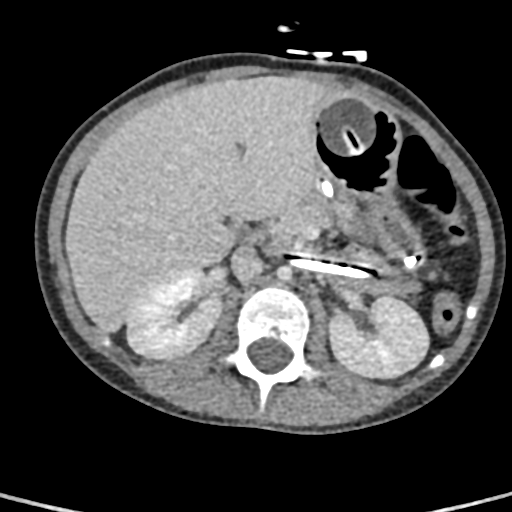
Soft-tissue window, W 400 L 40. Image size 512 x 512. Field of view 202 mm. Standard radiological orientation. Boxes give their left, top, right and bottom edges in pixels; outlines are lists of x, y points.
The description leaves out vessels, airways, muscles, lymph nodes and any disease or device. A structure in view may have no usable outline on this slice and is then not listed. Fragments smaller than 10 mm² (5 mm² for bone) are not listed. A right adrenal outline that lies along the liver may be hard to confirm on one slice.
CT, axial slice, 7-year-old female, with contrast.
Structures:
Spinal canal: outline (264, 338) (278, 340) (283, 343) (288, 349) (289, 353) (287, 361) (281, 368) (275, 371) (265, 371) (260, 369) (252, 359) (251, 350) (253, 345) (257, 341). Liver at outline (266, 76) (302, 79) (325, 88) (311, 115) (312, 181) (308, 190) (296, 202) (265, 217) (251, 220) (223, 217) (221, 222) (234, 232) (235, 240) (222, 259) (207, 265) (174, 265) (152, 275) (129, 296) (120, 326) (115, 331) (106, 331) (89, 317) (82, 306) (70, 274) (66, 250) (72, 200) (86, 167) (113, 133) (151, 106) (209, 84); 60.1 cm². The stomach is at outline (335, 92) (354, 94) (380, 106) (399, 125) (401, 136) (393, 169) (392, 192) (399, 208) (417, 230) (425, 251) (424, 262) (413, 271) (400, 268) (371, 239) (366, 221) (367, 203) (339, 184) (325, 170) (314, 151) (314, 112) (322, 99); 15.8 cm². Pancreas at outline (309, 193) (318, 194) (327, 202) (331, 213) (330, 225) (324, 226) (317, 223) (311, 223) (304, 226) (298, 234) (290, 238) (285, 238) (274, 233) (271, 227) (275, 219) (282, 212) (295, 205); 2.5 cm². Duodenum at outline (318, 172) (328, 177) (360, 208) (364, 215) (365, 228) (368, 237) (367, 243) (351, 237) (340, 228) (334, 218) (329, 202) (314, 188) (314, 179); 2.6 cm². The small intestine is at outline (271, 241) (316, 252) (335, 251) (350, 244) (360, 244) (379, 254) (403, 273) (419, 280) (422, 288) (409, 296) (375, 295) (352, 289) (270, 259) (262, 246); 7.2 cm². Large intestine: outline (408, 133) (422, 135) (453, 176) (459, 195) (461, 219) (468, 233) (468, 239) (462, 245) (451, 244) (439, 220) (425, 208) (405, 198) (396, 186) (396, 164) (402, 141); outline (442, 290) (449, 290) (454, 292) (459, 297) (462, 304) (462, 311) (459, 320) (456, 325) (445, 335) (437, 333) (434, 330) (430, 320) (433, 297) (437, 292); 8.5 cm². Right kidney at outline (178, 267) (198, 268) (203, 272) (205, 281) (199, 295) (176, 307) (174, 313) (177, 322) (181, 323) (202, 301) (216, 296) (221, 298) (219, 315) (210, 331) (193, 349) (167, 358) (146, 357) (128, 341) (126, 310) (132, 296) (143, 284); 9.5 cm². Left kidney: outline (381, 297) (394, 298) (411, 307) (422, 320) (429, 342) (425, 355) (412, 369) (398, 376) (376, 378) (356, 373) (337, 359) (330, 346) (329, 323) (334, 316) (347, 314) (368, 339) (375, 340) (378, 331) (370, 315) (370, 305); 8.8 cm². The bones are at outline (267, 288) (290, 292) (306, 310) (308, 326) (302, 355) (304, 363) (315, 373) (309, 378) (299, 375) (291, 381) (274, 383) (262, 406) (259, 384) (241, 373) (236, 364) (227, 358) (239, 348) (238, 322) (244, 305) (253, 295) with a hole (263, 335) (283, 340) (294, 352) (291, 362) (276, 374) (266, 375) (258, 371) (245, 352) (249, 343). Skin surface at outline (224, 52) (259, 52) (285, 62) (358, 62) (390, 76) (429, 108) (487, 179) (505, 225) (503, 289) (489, 330) (469, 364) (444, 391) (422, 407) (386, 423) (327, 435) (300, 435) (200, 423) (149, 407) (115, 389) (93, 373) (58, 332) (42, 295) (34, 257) (36, 208) (56, 156) (87, 118) (143, 78) (183, 60).